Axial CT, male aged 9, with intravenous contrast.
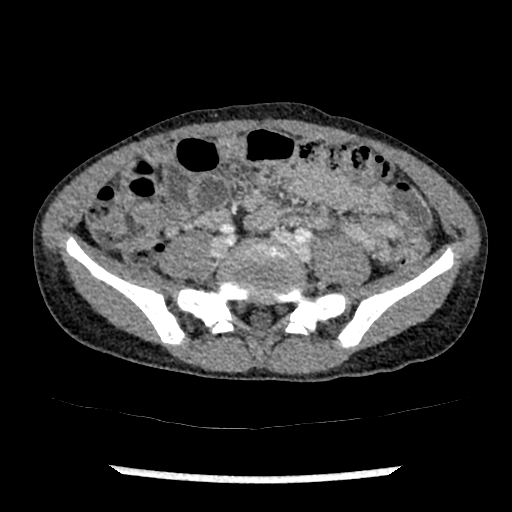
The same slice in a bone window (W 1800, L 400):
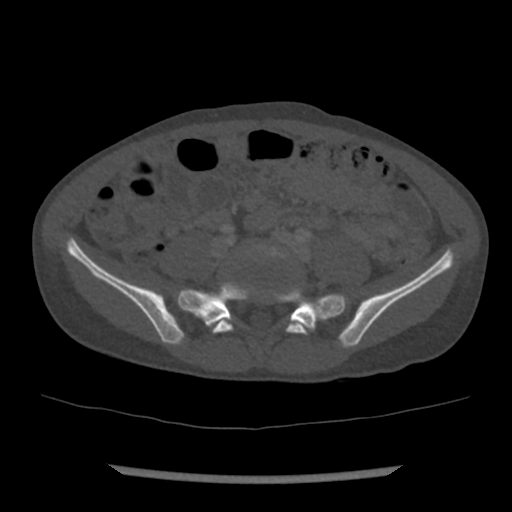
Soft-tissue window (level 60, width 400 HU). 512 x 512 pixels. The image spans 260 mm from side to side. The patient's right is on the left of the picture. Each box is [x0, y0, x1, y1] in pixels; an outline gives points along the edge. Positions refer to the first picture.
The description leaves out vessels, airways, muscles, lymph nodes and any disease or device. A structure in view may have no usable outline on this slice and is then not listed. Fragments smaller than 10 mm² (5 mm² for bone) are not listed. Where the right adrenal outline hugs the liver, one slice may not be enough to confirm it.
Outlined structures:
| Structure | Location |
|---|---|
| Small bowel | outline 258,127 271,128 292,137 292,158 332,178 388,186 398,180 408,183 427,202 432,224 422,231 404,229 390,239 388,243 394,249 394,258 383,262 340,230 343,219 362,220 369,215 334,209 295,195 279,185 262,190 251,176 258,169 238,160 226,161 215,170 231,186 225,204 183,219 169,217 162,169 178,141 184,137 218,139 237,136; outline 250,192 261,193 266,200 274,206 297,207 323,212 333,219 333,224 325,229 316,229 301,221 293,220 273,225 259,231 247,230 244,227 244,218 251,212 243,205 242,201 |
| Large bowel | outline 168,138 175,139 175,144 156,174 165,215 161,233 165,248 152,265 131,265 119,251 103,247 92,237 86,225 86,206 99,188 117,184 118,174 129,160; outline 301,138 337,141 346,145 363,144 377,155 387,158 393,164 394,172 389,179 381,182 334,177 294,158 296,143; [397, 231, 431, 266] |
| Bone | outline 71,237 89,258 106,271 131,284 153,290 160,294 163,297 167,310 175,318 184,334 181,341 177,344 163,342 147,316 133,301 113,286 94,276 81,262 71,256 66,249 66,242; outline 229,282 247,290 247,296 244,299 228,299 225,303 232,318 228,321 233,327 231,330 213,333 212,328 215,325 214,324 207,326 200,317 190,311 182,309 178,304 177,298 181,290 192,289 216,294 220,291 222,284; [271, 247, 283, 256]; outline 294,289 299,290 300,295 305,300 310,302 315,302 317,299 329,294 341,295 345,299 345,307 342,312 335,316 328,317 324,320 318,319 312,330 307,327 305,329 307,332 306,334 288,332 286,331 286,328 290,322 290,314 298,306 299,302 293,300 281,301 275,294 287,294; outline 448,248 453,254 453,263 448,269 390,305 373,321 357,344 348,347 344,347 341,344 338,337 353,319 363,300 375,294 401,286 417,277 439,259 |
| Body surface (skin) | outline 267,102 305,104 375,128 427,156 470,193 485,223 487,257 477,304 456,341 430,359 392,371 318,382 285,382 216,379 148,367 96,351 70,336 49,311 34,267 34,224 53,188 92,156 158,122 194,110 |